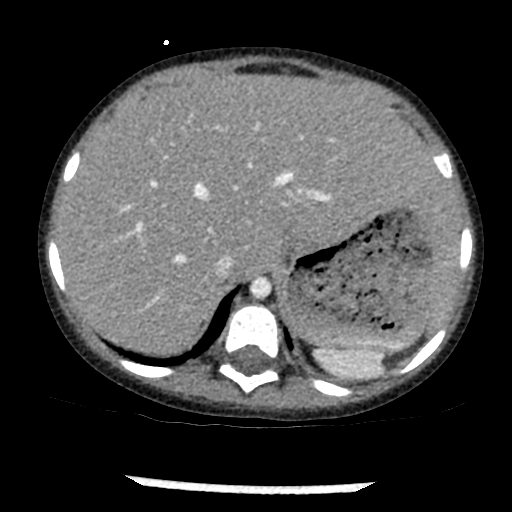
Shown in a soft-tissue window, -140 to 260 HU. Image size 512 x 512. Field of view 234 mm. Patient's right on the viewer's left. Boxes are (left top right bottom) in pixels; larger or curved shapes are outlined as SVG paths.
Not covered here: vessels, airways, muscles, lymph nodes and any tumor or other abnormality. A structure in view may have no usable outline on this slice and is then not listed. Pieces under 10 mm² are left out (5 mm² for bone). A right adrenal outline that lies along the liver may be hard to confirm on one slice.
CT, axial slice, 3-year-old female, with intravenous contrast.
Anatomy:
Right lung: (137 357 184 364); outline M230 293L232 294V297L229 302V310L227 312L225 322L219 334L202 351H200L197 354L193 353L195 346L206 335L210 328V325L220 307V304Z; 1.7 cm²
Liver: outline M244 73L320 78L356 88L399 114L424 141L454 196L461 226L453 300L443 322L433 332H426L436 279V249L432 234L413 208L393 201L378 207L331 241L288 248L276 259L227 279L212 295L189 342L176 352L154 355L128 349L101 335L81 315L64 280L57 232L62 199L90 141L158 88L199 78Z; 147.8 cm²
Spleen: (312 348 386 381); 4.1 cm²
Stomach: outline M388 203L401 204L413 210L424 222L433 243V285L421 332L410 345L398 350L319 346L300 339L290 325L282 298V283L289 263L303 252L344 237Z; 35.3 cm²
Bones: (49 243 64 289); (64 153 79 181); outline M122 361H128L145 366L167 368L171 372L159 377L142 376L127 369L122 364Z; outline M227 364L237 372L247 377L258 375L266 371H272L277 375V379L261 383L247 392L236 381H234L220 371V368L223 365Z; (226 306 277 356); (314 380 349 396); outline M442 330L444 332V335L438 346L421 363L407 371L402 372L401 371L415 357L419 351L438 332Z; (434 154 451 177); (460 229 471 267)
Skin surface: outline M240 46L310 50L370 68L401 83L437 119L455 147L473 187L483 229V267L467 325L450 354L432 374L400 397L370 411L337 419L272 421L209 417L167 407L122 387L91 366L66 339L48 304L38 263L40 212L53 167L74 130L103 97L143 68L178 54Z